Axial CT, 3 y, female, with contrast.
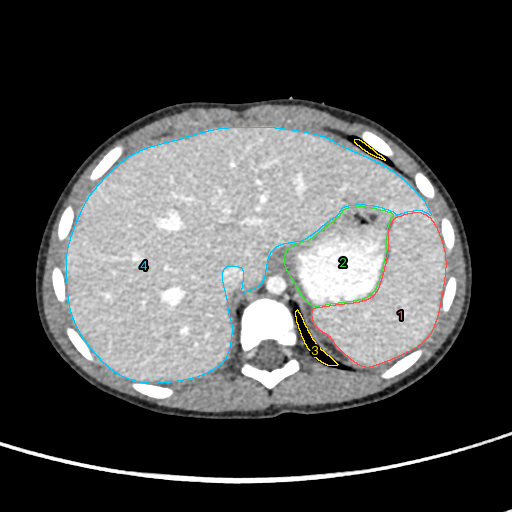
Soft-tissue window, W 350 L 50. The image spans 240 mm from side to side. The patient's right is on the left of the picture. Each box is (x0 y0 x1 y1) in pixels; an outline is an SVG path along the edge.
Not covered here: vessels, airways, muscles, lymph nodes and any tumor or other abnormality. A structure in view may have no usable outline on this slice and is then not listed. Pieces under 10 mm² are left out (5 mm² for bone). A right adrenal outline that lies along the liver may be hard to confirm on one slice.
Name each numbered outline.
1: spleen
2: stomach
3: left lung
4: liver
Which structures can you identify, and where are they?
Liver: outline M228 127H275L329 138L399 175L422 197L431 215L421 210L396 215L377 206L349 205L307 238L277 246L268 257L265 276L257 287L241 291L242 269L227 266L222 272V281L232 334L223 362L197 377L171 382L148 383L123 377L92 351L70 312L66 253L76 220L91 192L128 156L150 146Z
Stomach: outline M356 206L393 214L387 228L385 258L377 286L362 299L311 305L301 296L286 270L284 254L292 245L315 235L343 209Z
Left lung: outline M297 309L312 338L320 348L338 364L337 365H327L311 354L304 343L296 322L295 311Z; outline M354 139H359L364 142L378 154L381 155L385 160L376 157L362 149L354 142Z
Spleen: outline M412 212H421L431 218L445 251V277L437 319L429 336L417 347L382 363L361 366L314 325L311 312L315 307L358 302L371 297L384 270L389 225L395 217Z
Bones: (52 268 64 300); (58 207 73 239); (67 328 92 359); (90 147 121 179); (133 383 172 398); (241 298 295 350); outline M291 360H295L297 362L298 369L292 374L280 380L271 388L265 386L260 381L245 375L242 372V368L245 365L251 366L259 370L271 372L275 369L282 368Z; (363 132 392 155); (383 351 421 377); (415 173 434 197); (441 219 454 248); (443 277 456 310)
Skin surface: outline M281 98L320 102L375 122L413 150L442 183L463 224L471 263L469 305L454 342L430 371L400 392L371 407L335 415H284L242 423L171 419L149 413L94 386L76 372L52 345L40 320L36 300V264L40 243L52 210L67 183L105 140L156 110L188 102H253Z